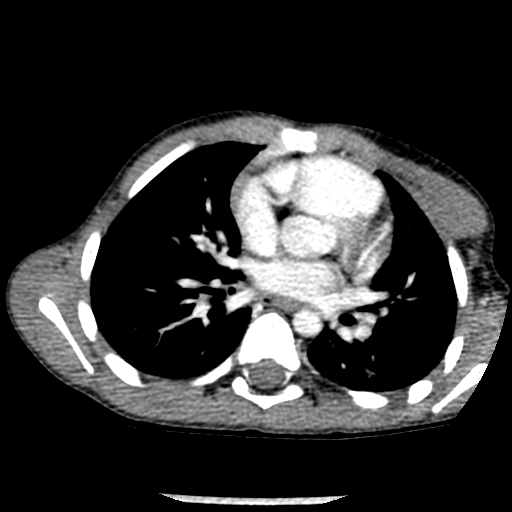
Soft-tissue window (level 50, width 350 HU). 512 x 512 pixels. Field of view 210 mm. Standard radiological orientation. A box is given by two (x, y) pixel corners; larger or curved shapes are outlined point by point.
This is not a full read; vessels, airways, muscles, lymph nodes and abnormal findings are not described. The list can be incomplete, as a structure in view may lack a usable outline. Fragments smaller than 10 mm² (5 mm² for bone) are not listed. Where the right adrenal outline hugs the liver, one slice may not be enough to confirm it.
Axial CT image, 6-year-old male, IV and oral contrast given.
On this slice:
Vertebral canal: (250, 360)-(283, 388)
Right lung: outline (220, 142) (242, 142) (259, 148) (237, 174) (230, 189) (229, 207) (240, 236) (237, 252) (231, 254) (226, 247) (214, 245) (207, 249) (217, 261) (237, 271) (240, 276) (229, 282) (219, 277) (210, 280) (194, 300) (192, 314) (203, 319) (213, 306) (221, 305) (228, 310) (244, 308) (248, 310) (249, 318) (238, 344) (215, 366) (183, 377) (149, 373) (117, 352) (98, 326) (90, 291) (98, 250) (117, 215) (156, 176) (189, 152); area 43.5 cm²
Left lung: (309, 333)-(339, 369); outline (398, 190) (410, 198) (439, 240) (455, 294) (451, 335) (441, 356) (424, 374) (407, 382) (398, 382) (371, 368) (359, 355) (359, 350) (369, 344) (377, 324) (399, 304) (414, 299) (409, 289) (416, 270) (407, 275) (398, 291) (375, 285) (394, 251) (397, 217) (392, 193); area 18.6 cm²
Heart: outline (300, 154) (332, 154) (353, 160) (369, 169) (386, 191) (392, 213) (389, 249) (377, 269) (353, 289) (319, 297) (282, 293) (260, 279) (244, 249) (237, 221) (238, 200) (244, 186) (266, 166); area 30.6 cm²
Thymus: outline (265, 150) (269, 150) (273, 154) (272, 158) (263, 165) (253, 170) (247, 176) (236, 195) (234, 201) (234, 208) (232, 209) (231, 193) (236, 176) (248, 163); area 1.1 cm²
Esophagus: (261, 295)-(298, 310)
Bone: outline (43, 297) (46, 297) (51, 300) (56, 306) (74, 341) (85, 359) (92, 367) (93, 371) (91, 373) (84, 367) (73, 347) (59, 328) (40, 310) (39, 301); (78, 302)-(96, 340); (81, 232)-(99, 279); (105, 354)-(140, 385); outline (183, 144) (187, 144) (190, 147) (165, 166) (133, 195) (130, 196) (129, 192) (132, 186) (145, 171) (161, 158); outline (229, 358) (231, 364) (229, 369) (225, 373) (210, 382) (202, 384) (194, 383) (198, 379) (202, 378) (219, 367); outline (238, 377) (245, 381) (247, 385) (247, 391) (253, 395) (276, 396) (281, 394) (288, 386) (291, 385) (297, 386) (302, 393) (296, 398) (278, 402) (269, 407) (263, 408) (254, 401) (236, 393) (232, 386) (232, 383); (238, 313)-(299, 370); (281, 129)-(316, 151); (349, 391)-(386, 408); (408, 380)-(431, 403); outline (481, 363) (486, 365) (478, 381) (450, 400) (438, 411) (433, 411) (432, 408) (439, 403) (470, 372) (473, 367); (444, 336)-(463, 373); outline (451, 247) (460, 259) (466, 276) (467, 294) (465, 303) (463, 305) (461, 304) (458, 297) (450, 266) (448, 252) (449, 248)
Body surface (skin): outline (227, 110) (256, 110) (300, 120) (354, 124) (383, 132) (444, 162) (464, 177) (484, 199) (494, 223) (496, 262) (510, 285) (507, 300) (510, 300) (510, 305) (479, 380) (447, 421) (428, 429) (404, 433) (311, 439) (284, 439) (249, 432) (205, 432) (143, 423) (118, 415) (73, 389) (48, 371) (24, 344) (1, 300) (2, 288) (15, 267) (32, 252) (72, 230) (88, 214) (126, 161) (155, 135) (184, 120)